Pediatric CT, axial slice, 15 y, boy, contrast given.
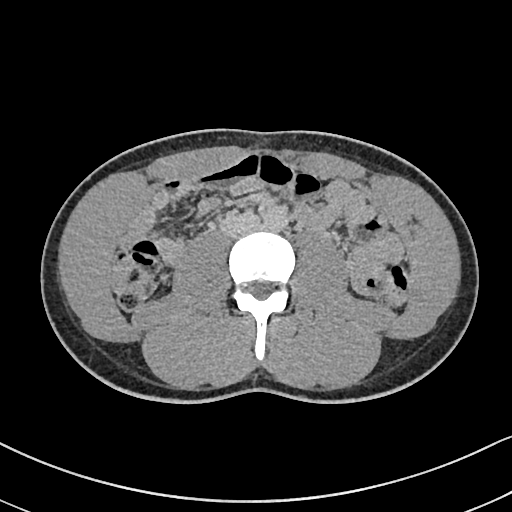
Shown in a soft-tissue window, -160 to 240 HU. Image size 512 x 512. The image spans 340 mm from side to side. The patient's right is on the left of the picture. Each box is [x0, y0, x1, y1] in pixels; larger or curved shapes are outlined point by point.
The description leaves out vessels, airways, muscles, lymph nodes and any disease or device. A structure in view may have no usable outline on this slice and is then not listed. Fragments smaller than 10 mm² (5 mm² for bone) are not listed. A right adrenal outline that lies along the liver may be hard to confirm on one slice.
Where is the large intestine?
Outline 140,238 151,240 158,248 162,258 162,274 153,292 134,310 126,312 118,304 117,295 111,288 114,257 117,252; [386, 263, 409, 307].
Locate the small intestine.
Outline 252,153 278,156 323,182 341,177 384,215 389,227 399,237 404,255 388,266 385,293 381,299 362,296 351,285 348,262 356,243 345,219 339,215 328,227 311,228 298,216 292,199 282,189 272,192 264,188 238,196 230,196 220,189 198,189 162,207 155,216 153,227 184,245 179,258 170,267 165,264 158,243 149,236 142,235 118,246 164,182 206,174; outline 216,196 221,199 221,204 214,210 196,221 194,217 197,212 199,202 205,197.
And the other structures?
Bones: outline 256,232 273,233 286,240 291,246 295,262 286,282 262,278 238,284 235,282 229,270 230,252 241,238; outline 237,290 242,293 248,293 260,301 267,299 274,292 280,292 284,290 287,293 284,308 281,311 271,312 267,317 264,354 261,359 259,359 255,354 255,342 257,335 256,320 250,312 243,311 238,307 237,301 234,297 234,294
Skin surface: outline 208,128 258,132 313,130 338,134 392,152 428,176 463,218 473,241 479,271 471,319 451,352 415,383 388,395 350,403 313,403 261,391 204,403 167,403 123,393 80,365 54,332 40,287 42,253 57,213 74,189 114,156 165,136